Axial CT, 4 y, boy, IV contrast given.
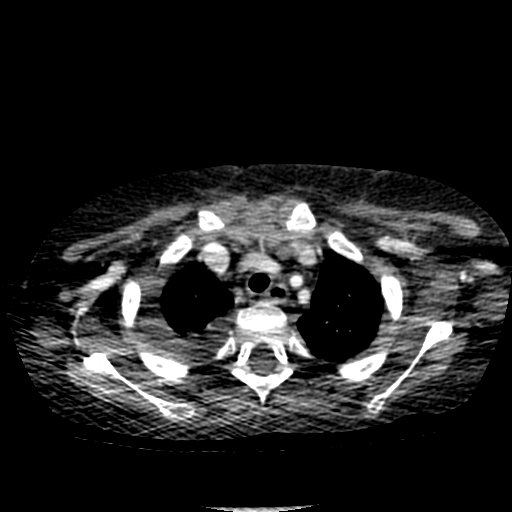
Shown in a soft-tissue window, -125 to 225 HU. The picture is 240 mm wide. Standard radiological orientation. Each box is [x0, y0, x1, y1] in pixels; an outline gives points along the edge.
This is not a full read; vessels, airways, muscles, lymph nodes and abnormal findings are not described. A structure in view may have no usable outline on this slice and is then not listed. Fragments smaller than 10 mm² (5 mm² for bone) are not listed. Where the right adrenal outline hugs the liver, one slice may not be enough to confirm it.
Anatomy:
Right lung: outline 191,262 202,264 227,286 233,297 233,305 222,315 208,322 201,331 181,334 164,317 159,300 165,285 172,276; 8.0 cm². Spinal canal: [249, 347, 276, 371]. Esophagus at [264, 282, 289, 303]. Left lung: outline 325,250 332,250 364,266 378,282 385,308 370,346 333,371 317,366 295,325 298,310 310,297 311,270; 16.5 cm². Bones: outline 96,352 105,352 106,359 119,375 126,381 103,370 93,371 86,369 84,367 84,359 88,358; [122, 283, 140, 324]; [130, 384, 137, 389]; outline 139,391 144,392 155,398 164,400 171,404 188,404 193,408 194,414 190,417 186,417 183,419 166,415 160,410 160,408 156,404 144,397; outline 142,353 149,353 166,359 171,359 182,366 185,372 183,376 177,381 166,379 152,371 146,365 141,355; outline 181,236 186,236 190,240 191,244 189,248 176,261 162,262 161,258 164,253; [200, 212, 222, 230]; [220, 338, 235, 356]; outline 284,367 290,369 291,373 285,379 274,386 265,395 263,400 253,387 251,387 233,373 233,370 239,369 256,376 278,376 282,373 282,368; [237, 301, 285, 333]; [237, 342, 252, 365]; [266, 338, 286, 362]; [287, 204, 314, 229]; [288, 337, 305, 355]; outline 334,233 341,235 349,242 360,253 361,258 354,259 334,249 331,246 328,239; outline 376,354 382,354 383,360 379,367 367,377 359,380 351,380 343,375 342,370 345,366; outline 408,370 409,371 407,374 399,381 389,394 381,399 383,401 383,404 379,409 377,410 374,407 370,407 368,405 374,396 384,393; [382, 278, 401, 317]; outline 433,322 447,322 451,327 451,331 447,337 438,340 432,344 412,364 419,354 426,336 432,327. The skin surface is at outline 259,163 335,164 424,176 469,197 510,236 510,303 487,363 468,396 446,411 412,415 358,431 281,433 196,442 121,435 76,423 56,412 38,389 18,349 1,300 1,269 18,269 26,265 62,219 110,188 170,171.